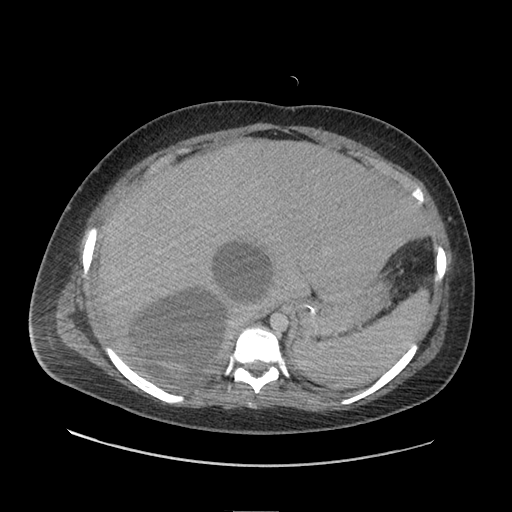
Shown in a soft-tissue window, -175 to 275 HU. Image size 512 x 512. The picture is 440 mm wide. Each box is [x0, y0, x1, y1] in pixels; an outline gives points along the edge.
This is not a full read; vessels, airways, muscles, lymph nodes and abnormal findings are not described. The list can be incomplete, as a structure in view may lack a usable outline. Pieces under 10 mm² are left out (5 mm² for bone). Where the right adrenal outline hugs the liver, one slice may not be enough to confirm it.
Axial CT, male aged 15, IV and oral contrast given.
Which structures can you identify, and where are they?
| Label | Position |
|---|---|
| Liver | outline 244,139 301,141 341,154 419,203 427,213 431,232 397,248 367,287 349,301 325,301 311,291 265,309 238,330 221,368 208,384 190,392 170,391 129,365 110,341 97,293 102,239 120,207 159,172 181,160 |
| Spinal canal | [248, 360, 264, 373] |
| Spleen | outline 425,286 429,301 419,331 400,358 380,375 355,387 340,388 317,383 296,367 292,353 296,339 325,339 364,328 392,312 |
| Stomach | outline 380,276 383,276 389,283 389,295 383,307 366,322 346,331 330,335 309,336 298,330 297,301 313,298 331,306 348,304 357,299 |
| Bones | outline 93,229 96,231 96,239 89,267 87,271 84,272 82,257 83,250 88,234; outline 108,348 112,350 132,371 140,377 166,393 175,396 180,396 182,399 176,402 167,402 138,387 131,382 116,367 108,354; outline 252,328 259,328 268,331 275,336 287,375 283,372 280,364 277,361 267,362 257,359 252,362 244,363 235,358 233,359 231,369 228,373 226,373 230,364 230,357 233,356 236,350 236,343 239,336 246,329; outline 271,367 274,367 278,371 277,378 275,380 265,383 257,393 248,383 241,380 236,380 234,378 234,373 238,368 243,368 252,377 258,378 267,372; outline 413,345 416,347 416,349 411,359 389,381 375,391 359,399 349,403 342,402 369,389; [413, 188, 423, 201]; [436, 248, 446, 278] |
| Skin surface | outline 221,100 251,100 280,106 314,104 366,114 404,132 437,163 455,194 465,222 473,256 475,295 471,331 463,358 447,384 434,396 399,413 344,429 290,435 238,435 189,429 142,417 65,385 41,367 28,333 30,299 50,237 77,188 108,152 147,122 187,106 |